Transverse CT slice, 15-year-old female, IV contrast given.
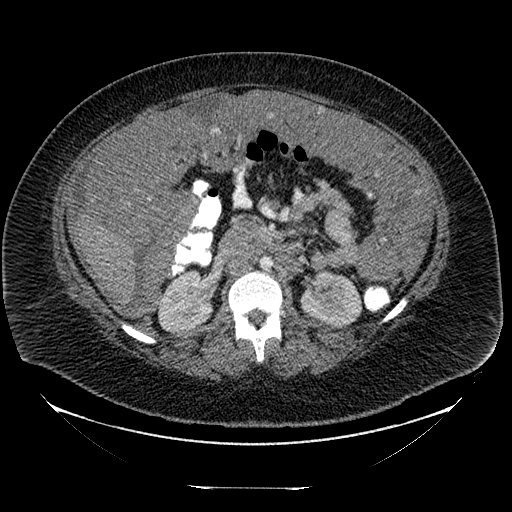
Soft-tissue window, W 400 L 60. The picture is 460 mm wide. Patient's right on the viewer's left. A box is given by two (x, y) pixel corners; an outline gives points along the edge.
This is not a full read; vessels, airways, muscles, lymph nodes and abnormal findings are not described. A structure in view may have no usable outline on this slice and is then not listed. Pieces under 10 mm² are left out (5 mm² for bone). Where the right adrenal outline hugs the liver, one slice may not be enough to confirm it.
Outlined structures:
Spinal canal: outline (254, 308) (261, 309) (265, 312) (264, 319) (259, 324) (254, 324) (249, 319) (248, 313)
Liver: outline (82, 210) (129, 241) (134, 247) (135, 288) (133, 300) (129, 305) (119, 303) (106, 291) (80, 250) (76, 236) (76, 221) (78, 213)
Pancreas: outline (240, 214) (249, 214) (259, 218) (260, 221) (258, 227) (251, 233) (244, 233) (236, 230) (233, 227) (231, 221) (235, 216)
Duodenum: outline (229, 228) (244, 235) (257, 234) (268, 244) (291, 242) (297, 246) (301, 251) (270, 251) (261, 247) (245, 250) (235, 245) (219, 246) (217, 244) (220, 238)
Small intestine: outline (261, 128) (277, 132) (281, 140) (301, 144) (311, 159) (303, 165) (281, 156) (275, 150) (267, 153) (261, 165) (252, 163) (246, 172) (250, 195) (255, 199) (267, 194) (273, 196) (281, 206) (290, 201) (289, 192) (293, 186) (303, 191) (309, 184) (317, 191) (319, 188) (313, 178) (329, 182) (354, 208) (359, 247) (359, 260) (355, 266) (313, 267) (310, 257) (314, 252) (337, 251) (340, 248) (324, 229) (324, 208) (314, 208) (300, 222) (281, 223) (254, 209) (233, 206) (233, 169) (243, 159) (245, 143)
Large intestine: outline (198, 178) (205, 178) (220, 187) (222, 211) (212, 230) (213, 242) (210, 248) (212, 260) (207, 267) (191, 265) (177, 275) (171, 276) (169, 268) (174, 261) (173, 254) (176, 244) (185, 235) (187, 227) (199, 206) (199, 198) (191, 189) (193, 181); outline (350, 179) (358, 180) (367, 184) (375, 192) (376, 198) (374, 200) (368, 199) (363, 190) (346, 182); outline (369, 284) (384, 285) (387, 288) (390, 296) (390, 303) (373, 313) (367, 311) (363, 303) (363, 293)
Right kidney: outline (190, 271) (197, 271) (199, 274) (199, 281) (195, 292) (199, 296) (211, 301) (211, 314) (203, 323) (192, 328) (178, 332) (166, 331) (161, 327) (158, 319) (158, 307) (161, 297) (172, 281)
Left kidney: outline (322, 271) (343, 276) (353, 284) (361, 302) (361, 311) (355, 320) (341, 326) (332, 326) (313, 317) (302, 308) (300, 301) (304, 290) (315, 276)
Bones: outline (123, 325) (129, 326) (147, 335) (154, 341) (145, 342) (132, 336) (123, 328); outline (253, 272) (267, 275) (274, 280) (278, 284) (282, 299) (278, 316) (280, 337) (269, 337) (265, 341) (261, 361) (257, 359) (254, 345) (250, 339) (237, 338) (234, 314) (229, 303) (229, 292) (233, 284) (241, 277) with a hole (255, 307) (270, 313) (266, 323) (259, 330) (256, 330) (243, 315); outline (402, 300) (405, 301) (405, 304) (401, 310) (393, 317) (385, 320) (386, 316)
Skin surface: outline (239, 51) (309, 54) (365, 70) (414, 99) (438, 121) (457, 145) (478, 177) (490, 204) (500, 262) (502, 324) (490, 356) (477, 371) (361, 419) (315, 427) (267, 429) (189, 425) (141, 415) (104, 401) (23, 359) (2, 296) (1, 230) (21, 176) (42, 142) (75, 106) (123, 76) (185, 56)